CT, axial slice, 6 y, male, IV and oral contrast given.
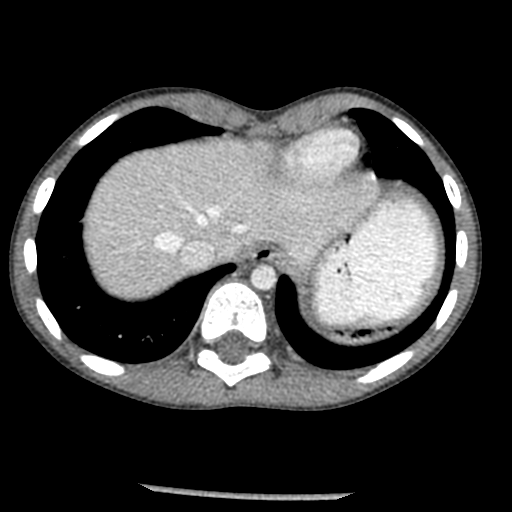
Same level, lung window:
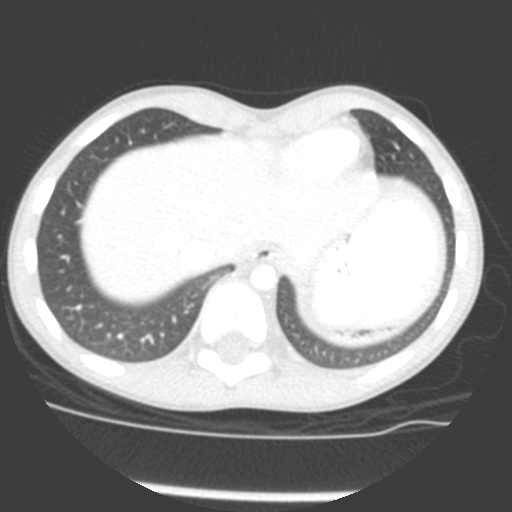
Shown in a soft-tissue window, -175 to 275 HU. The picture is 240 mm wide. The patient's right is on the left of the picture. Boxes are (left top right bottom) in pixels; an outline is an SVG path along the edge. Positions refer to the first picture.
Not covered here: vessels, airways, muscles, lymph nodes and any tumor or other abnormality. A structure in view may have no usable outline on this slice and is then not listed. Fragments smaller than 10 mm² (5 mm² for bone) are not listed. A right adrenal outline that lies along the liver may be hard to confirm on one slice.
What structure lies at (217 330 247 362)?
Spinal canal.
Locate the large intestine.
Outline M399 322L406 323L391 334L358 344L337 341L329 337L325 333L327 329L352 330L360 328H379Z.
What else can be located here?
Right lung: outline M150 107L173 110L220 132L135 149L119 157L98 178L79 220L81 246L95 284L114 299L141 303L219 266L231 264L234 268L210 287L195 322L176 348L163 357L132 363L94 353L64 332L40 289L36 234L56 182L73 157L118 120Z
Liver: outline M216 137L263 142L273 154L282 181L300 191L318 190L341 178L363 173L369 174L380 190L364 211L317 248L303 281L284 264L281 244L271 239H258L241 258L185 275L151 295L125 299L108 293L90 269L84 248L85 212L100 180L130 154Z
Esophagus: (248 242 280 264)
Left lung: outline M353 108L379 113L425 153L441 179L451 205L455 258L447 293L435 318L417 339L381 361L349 369H330L303 358L280 329L275 296L281 276L292 282L299 314L309 328L334 344L357 347L390 338L417 319L438 293L446 259L444 231L435 208L406 181L385 178L376 173L366 139L348 113Z
Heart: outline M338 121L352 125L361 136L363 150L356 164L344 174L312 189H303L286 181L278 163L283 147L311 130Z
Stomach: outline M392 184L420 194L437 218L443 260L432 295L410 317L351 328L318 325L306 308L307 281L314 257Z
Bones: (23 239 36 272); (33 178 54 212); (36 299 60 339); outline M112 114H117V116L95 137L81 145L78 142L80 138L92 126L100 120Z; (81 355 123 375); outline M203 350L214 352L219 360L225 364L232 366L242 363L247 356L257 353H262L265 355L270 362L267 369L248 375L234 384L228 385L215 373L198 363L199 354Z; outline M234 282L251 290L261 302L266 327L265 336L260 341L250 339L240 330L234 328L210 340H207L202 335V322L209 299L217 289Z; outline M407 351L412 352L411 357L397 369L372 382L364 383L358 381L359 378L367 374L382 362Z; (393 118 423 144); (436 289 457 329); (443 174 461 208); (456 231 467 267)
Skin surface: outline M175 87L205 90L254 108H274L329 88H358L391 102L431 135L457 169L473 202L481 238V269L475 295L465 316L427 363L379 393L332 409H175L145 403L101 387L67 368L42 346L18 312L9 276L12 231L26 192L61 145L102 109L132 94Z